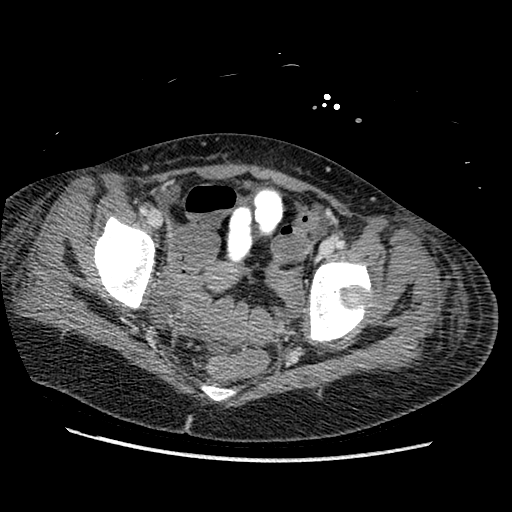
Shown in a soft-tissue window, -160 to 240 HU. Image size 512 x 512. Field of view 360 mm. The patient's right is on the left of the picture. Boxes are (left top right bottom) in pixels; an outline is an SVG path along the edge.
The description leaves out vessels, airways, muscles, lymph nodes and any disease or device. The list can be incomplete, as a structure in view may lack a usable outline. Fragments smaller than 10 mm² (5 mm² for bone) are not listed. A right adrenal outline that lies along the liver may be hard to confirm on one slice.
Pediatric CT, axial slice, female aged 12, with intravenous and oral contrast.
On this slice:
Gonad at (150 280 173 328). Large bowel: outline M204 183H227L236 192L235 207L218 229L219 253L200 271L204 290L215 299L229 295L235 302L243 300L250 306L263 308L272 303L275 299L267 283L266 272L272 257V240L280 226L294 217L296 202L309 206L317 201L327 210L329 229L305 257L302 319L291 334L274 339L265 348L208 340L190 330L178 313L175 290L165 271L174 254V232L189 220L183 208L184 198L192 187Z. The uterus with cervix is at (203 261 242 293). Rectum at (207 348 268 381). The small bowel is at outline M263 186L276 188L281 200V214L271 240L268 243L252 246L241 261H230L226 258V237L230 216L244 197L251 191Z. The head of the left femur is at (344 290 360 306). Remaining bones at outline M111 217L144 232L154 245L150 276L137 307L126 305L109 293L101 281L95 264V246Z; outline M203 386H213L224 390H231L233 393L222 399L217 400L207 394L202 388Z; outline M331 262L364 266L370 287L368 290L357 284L341 287L339 298L342 305L348 309L362 306L364 311L362 318L340 337L316 340L310 336L311 287L317 270L322 265Z. The body surface (skin) is at outline M215 133L264 136L324 156L466 248L487 276L497 305L495 340L481 368L445 397L381 427L356 435L277 447L213 444L136 427L96 413L38 383L22 359L1 294V217L9 198L21 188L48 176L94 166L153 144Z.